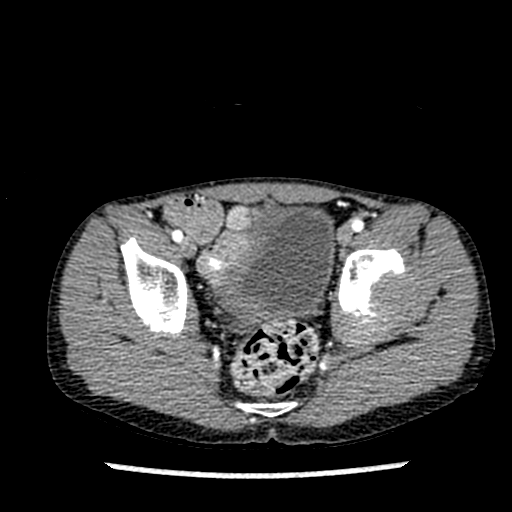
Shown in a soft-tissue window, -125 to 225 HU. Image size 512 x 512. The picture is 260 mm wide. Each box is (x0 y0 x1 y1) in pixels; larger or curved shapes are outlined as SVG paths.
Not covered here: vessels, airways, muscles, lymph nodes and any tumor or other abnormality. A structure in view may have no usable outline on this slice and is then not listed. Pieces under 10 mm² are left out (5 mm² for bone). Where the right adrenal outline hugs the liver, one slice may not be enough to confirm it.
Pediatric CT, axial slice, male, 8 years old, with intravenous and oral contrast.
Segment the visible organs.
Small intestine: outline M174 197L210 199L225 209L235 205L247 206L259 216L260 227L249 253L235 274L221 287L215 288L206 282L196 268L195 260L201 251L200 245L164 215L166 202Z
Urinary bladder: outline M288 205L320 210L333 220L335 252L321 301L311 313H273L235 330L221 305L223 291L252 253L267 213Z
Rectum: outline M283 315L299 318L309 325L315 336L316 353L307 376L298 387L278 396L257 398L241 393L235 387L230 372V356L235 344L251 329Z
Skeleton: outline M131 238L135 239L144 252L173 264L183 275L186 288L185 317L182 328L176 333L152 330L136 312L130 296L128 275L121 249L122 245Z; outline M283 402L288 404L292 402L295 404L287 410L271 416L261 413L259 411H247L239 406V404H277Z; outline M359 250H394L400 256L403 264V269L400 272L393 270L385 271L372 282L369 287V305L367 308L368 313L366 314H356L344 309L340 304L338 296L346 260L351 254Z
Outer skin contour: outline M253 176L315 179L413 198L442 210L461 224L481 259L493 323L491 353L474 386L445 409L421 421L365 441L333 446L193 443L138 429L67 397L56 385L48 365L46 319L56 265L79 224L98 207L120 198L212 180Z